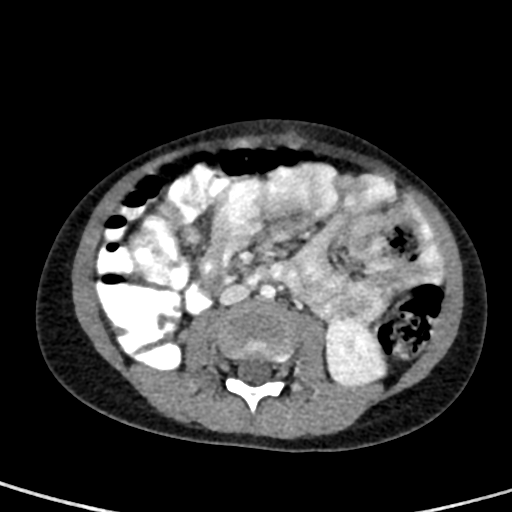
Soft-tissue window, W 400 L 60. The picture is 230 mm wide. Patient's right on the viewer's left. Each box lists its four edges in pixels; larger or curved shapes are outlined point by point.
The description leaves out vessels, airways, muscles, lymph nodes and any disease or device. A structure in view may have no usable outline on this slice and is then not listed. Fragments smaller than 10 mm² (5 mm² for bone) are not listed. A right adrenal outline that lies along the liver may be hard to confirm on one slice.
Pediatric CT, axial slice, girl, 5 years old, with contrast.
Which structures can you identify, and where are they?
| Structure | Location |
|---|---|
| Small intestine | outline (203, 161) (231, 180) (293, 169) (306, 161) (321, 162) (349, 173) (389, 178) (403, 188) (419, 208) (441, 260) (442, 279) (440, 282) (423, 279) (399, 289) (370, 329) (349, 317) (326, 321) (306, 303) (293, 297) (282, 283) (264, 282) (249, 286) (242, 282) (253, 267) (291, 257) (324, 226) (325, 223) (319, 220) (291, 237) (254, 245) (235, 254) (227, 264) (216, 300) (197, 313) (184, 311) (182, 293) (178, 289) (150, 285) (141, 278) (130, 255) (128, 236) (171, 183) |
| Large intestine | outline (152, 171) (160, 174) (167, 185) (131, 227) (126, 236) (126, 246) (133, 268) (145, 285) (174, 290) (180, 295) (181, 317) (174, 336) (180, 350) (180, 363) (167, 369) (146, 365) (122, 348) (106, 317) (94, 279) (96, 253) (108, 219) (134, 184); outline (274, 145) (291, 146) (297, 149) (303, 157) (299, 163) (292, 167) (278, 167) (267, 173) (241, 177) (225, 175) (215, 165) (216, 156) (223, 148); outline (428, 281) (440, 284) (445, 289) (445, 300) (426, 347) (415, 359) (407, 363) (396, 363) (386, 359) (380, 353) (373, 337) (376, 322) (399, 292) (414, 284); outline (401, 220) (411, 221) (415, 224) (423, 243) (423, 253) (420, 260) (416, 264) (405, 264) (398, 261) (387, 251) (382, 243) (380, 236) (382, 229) |
| Left kidney | outline (340, 319) (351, 320) (361, 325) (368, 331) (373, 340) (385, 366) (385, 372) (371, 383) (345, 385) (338, 383) (330, 373) (326, 359) (326, 332) (332, 322) |
| Bones | outline (229, 378) (239, 380) (250, 387) (261, 386) (268, 382) (281, 382) (283, 386) (279, 393) (275, 396) (262, 396) (257, 401) (255, 409) (252, 411) (250, 406) (242, 396) (230, 391) (227, 388) (226, 381); left=276, top=355, right=287, bottom=361 |
| Skin surface | outline (279, 117) (329, 124) (376, 144) (421, 177) (458, 217) (479, 257) (487, 300) (481, 352) (464, 388) (434, 419) (405, 435) (356, 449) (311, 453) (214, 445) (167, 437) (119, 422) (80, 401) (50, 371) (40, 350) (35, 324) (36, 296) (44, 263) (69, 214) (104, 177) (151, 148) (227, 122) |